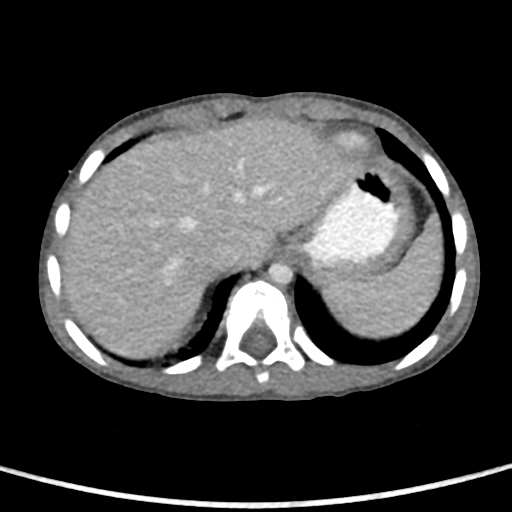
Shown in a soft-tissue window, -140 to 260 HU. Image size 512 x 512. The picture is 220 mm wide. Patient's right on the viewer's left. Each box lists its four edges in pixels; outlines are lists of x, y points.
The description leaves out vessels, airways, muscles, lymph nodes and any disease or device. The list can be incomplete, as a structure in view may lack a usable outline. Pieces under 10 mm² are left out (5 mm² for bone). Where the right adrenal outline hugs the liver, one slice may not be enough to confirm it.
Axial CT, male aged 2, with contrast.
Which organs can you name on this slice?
Liver, right lung, spinal canal, stomach, left lung, spleen and heart.
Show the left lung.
Outline (381, 131) (402, 144) (424, 166) (440, 196) (450, 226) (453, 280) (442, 313) (431, 330) (416, 345) (386, 361) (356, 363) (334, 357) (316, 343) (298, 312) (297, 288) (309, 297) (324, 323) (334, 334) (358, 348) (376, 349) (401, 339) (423, 320) (442, 290) (448, 262) (448, 236) (436, 198) (417, 175) (387, 152) (380, 136); 8.9 cm².
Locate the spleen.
Outline (432, 213) (439, 216) (442, 264) (439, 283) (427, 309) (409, 327) (389, 337) (369, 338) (348, 330) (325, 301) (323, 288) (336, 280) (370, 279) (393, 270) (406, 256); 13.6 cm².
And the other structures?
- Liver: outline (254, 120) (278, 120) (311, 130) (337, 150) (351, 156) (362, 156) (363, 166) (299, 225) (279, 235) (258, 263) (243, 262) (241, 250) (230, 241) (214, 245) (209, 283) (192, 323) (177, 341) (145, 358) (128, 357) (107, 348) (78, 321) (63, 286) (64, 249) (72, 215) (82, 195) (109, 164) (145, 141) (206, 132); 75.4 cm²
- Right lung: left=114, top=144, right=128, bottom=154; outline (224, 292) (225, 303) (217, 326) (206, 345) (202, 349) (195, 351) (194, 349) (204, 330) (204, 327) (209, 320) (214, 304); 1.3 cm²
- Spinal canal: outline (253, 327) (265, 328) (268, 330) (273, 338) (273, 344) (270, 351) (262, 357) (252, 355) (246, 349) (243, 343) (244, 336) (248, 330)
- Stomach: outline (374, 159) (394, 168) (411, 194) (415, 228) (406, 250) (388, 270) (371, 277) (325, 278) (309, 274) (287, 253) (285, 236) (302, 225); 19.1 cm²
- Heart: outline (351, 131) (361, 134) (369, 141) (370, 148) (366, 153) (348, 153) (338, 147) (331, 139) (331, 137) (336, 134); 1.3 cm²
- Bones: left=47, top=256, right=60, bottom=294; left=55, top=204, right=69, bottom=234; outline (66, 320) (71, 321) (98, 351) (105, 363) (104, 364) (98, 363) (92, 359) (74, 341) (66, 329); left=79, top=150, right=103, bottom=182; left=166, top=357, right=200, bottom=373; outline (260, 280) (273, 286) (282, 294) (287, 307) (289, 339) (302, 358) (303, 365) (295, 370) (281, 360) (270, 364) (263, 362) (278, 344) (275, 334) (264, 318) (256, 316) (238, 343) (238, 349) (256, 362) (253, 365) (243, 361) (235, 362) (220, 370) (216, 365) (228, 338) (226, 319) (230, 303) (239, 289) (248, 283); outline (298, 327) (300, 327) (308, 339) (332, 361) (331, 364) (326, 365) (319, 363) (313, 360) (307, 354) (294, 339) (294, 333); outline (433, 335) (437, 337) (436, 342) (425, 355) (409, 365) (398, 369) (396, 368) (397, 365) (409, 353); left=424, top=155, right=448, bottom=194; left=451, top=270, right=466, bottom=312; left=452, top=213, right=466, bottom=253
- Skin surface: outline (304, 91) (348, 96) (392, 112) (420, 135) (453, 178) (471, 218) (479, 258) (477, 301) (471, 321) (458, 343) (430, 367) (388, 385) (346, 395) (293, 401) (200, 401) (167, 397) (104, 379) (69, 356) (52, 336) (42, 313) (38, 260) (52, 201) (86, 149) (125, 117) (165, 102) (210, 93) (268, 95)